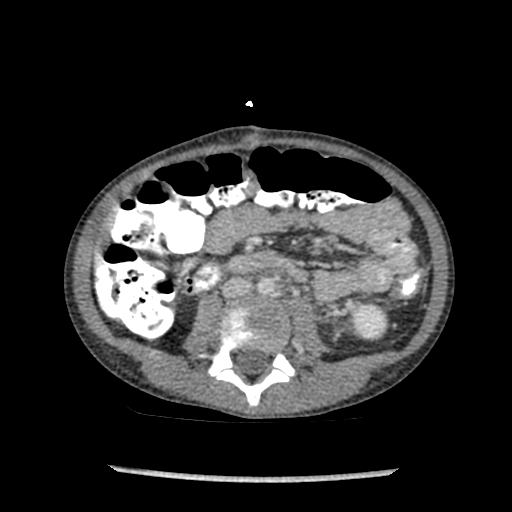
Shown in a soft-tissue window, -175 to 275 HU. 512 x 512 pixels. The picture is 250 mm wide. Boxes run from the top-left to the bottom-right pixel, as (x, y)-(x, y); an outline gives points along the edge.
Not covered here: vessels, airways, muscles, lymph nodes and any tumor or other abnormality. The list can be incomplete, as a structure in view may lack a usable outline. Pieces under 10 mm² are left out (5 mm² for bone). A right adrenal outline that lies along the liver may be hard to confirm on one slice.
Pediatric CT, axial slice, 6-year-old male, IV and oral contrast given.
Structures:
Small bowel: outline (387, 200) (396, 200) (409, 218) (408, 235) (419, 254) (416, 264) (383, 292) (365, 290) (331, 301) (319, 301) (307, 284) (274, 266) (227, 273) (203, 293) (184, 294) (186, 274) (204, 261) (227, 262) (244, 254) (273, 252) (308, 270) (350, 272) (376, 259) (364, 243) (307, 225) (248, 233) (221, 252) (206, 252) (203, 245) (207, 227) (220, 212) (249, 204) (273, 213) (298, 210) (318, 216)
Large bowel: outline (261, 145) (304, 147) (353, 158) (384, 176) (392, 184) (393, 192) (378, 202) (323, 213) (295, 207) (274, 210) (250, 201) (221, 209) (207, 221) (200, 250) (177, 255) (170, 261) (170, 270) (180, 284) (180, 291) (173, 305) (173, 324) (165, 334) (141, 338) (120, 321) (106, 316) (94, 294) (93, 255) (100, 226) (114, 206) (147, 174) (161, 166); outline (422, 262) (425, 262) (427, 267) (426, 276) (423, 285) (416, 297) (413, 300) (406, 303) (393, 302) (390, 297) (390, 290) (394, 282) (398, 278) (415, 269)
Left kidney: outline (363, 304) (374, 306) (380, 309) (384, 314) (386, 319) (386, 326) (381, 334) (374, 337) (361, 337) (355, 332) (352, 326) (352, 313) (356, 308)
Bone: outline (237, 331) (249, 333) (228, 352) (232, 363) (230, 369) (246, 385) (253, 386) (261, 383) (275, 368) (273, 362) (278, 354) (282, 355) (294, 370) (293, 375) (289, 377) (288, 381) (272, 383) (265, 388) (260, 393) (256, 405) (251, 405) (246, 394) (235, 384) (217, 379) (208, 371) (212, 366) (214, 357) (220, 352) (221, 347) (224, 344) (223, 339) (225, 337) (233, 337) (233, 332)
Body surface (skin): outline (234, 126) (309, 132) (348, 142) (406, 174) (437, 209) (453, 254) (455, 281) (449, 314) (437, 340) (421, 362) (382, 393) (321, 415) (244, 419) (174, 403) (141, 391) (111, 373) (82, 342) (66, 305) (64, 264) (76, 225) (88, 205) (111, 180) (131, 166) (193, 138)